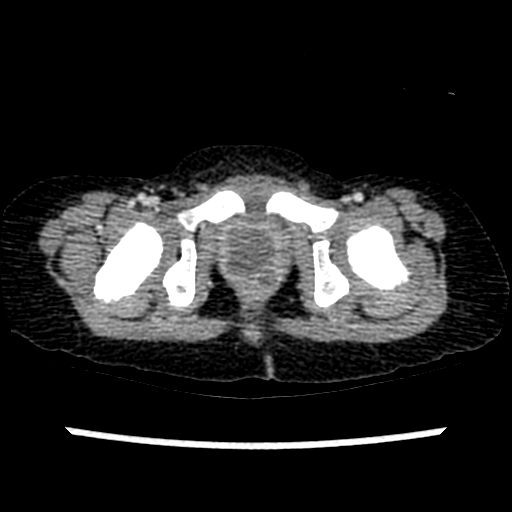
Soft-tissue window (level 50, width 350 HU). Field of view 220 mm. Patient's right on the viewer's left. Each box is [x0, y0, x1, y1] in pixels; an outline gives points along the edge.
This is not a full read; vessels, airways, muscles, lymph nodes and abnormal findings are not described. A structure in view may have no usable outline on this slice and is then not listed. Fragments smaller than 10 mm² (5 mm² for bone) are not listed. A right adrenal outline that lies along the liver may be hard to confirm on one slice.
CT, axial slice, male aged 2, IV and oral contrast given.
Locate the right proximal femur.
Outline 136,223 158,229 163,241 161,258 154,271 132,295 122,300 101,299 95,293 96,273 103,266 118,241.
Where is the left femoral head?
Outline 373,225 383,227 391,233 395,242 395,250 408,272 405,281 389,291 381,290 361,278 350,263 347,250 348,236.
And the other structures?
- Prostate: outline 242,217 270,218 279,222 287,233 290,246 289,263 286,271 272,283 257,286 237,285 227,280 218,268 220,231 228,221
- Rectum: [238, 286, 275, 320]
- Other bones: [163, 239, 196, 306]; outline 225,190 232,191 241,198 244,206 244,210 242,212 237,211 219,222 211,222 207,219 203,219 199,221 192,230 187,229 179,220 180,214 189,212 207,201 218,192; outline 278,192 289,192 312,205 332,209 337,212 337,216 329,227 321,231 314,232 312,228 305,222 295,222 278,212 269,212 267,210 266,206 269,200 275,193; [313, 240, 349, 307]
- Skin surface: outline 228,144 283,148 336,176 403,176 435,182 455,192 482,224 510,275 510,303 495,335 472,351 386,375 332,384 287,384 263,380 205,382 106,366 43,349 16,331 1,303 0,271 1,212 14,197 36,182 61,175 150,176 171,168 198,150